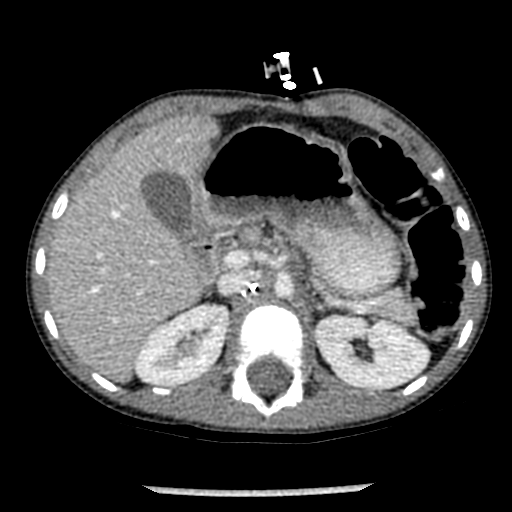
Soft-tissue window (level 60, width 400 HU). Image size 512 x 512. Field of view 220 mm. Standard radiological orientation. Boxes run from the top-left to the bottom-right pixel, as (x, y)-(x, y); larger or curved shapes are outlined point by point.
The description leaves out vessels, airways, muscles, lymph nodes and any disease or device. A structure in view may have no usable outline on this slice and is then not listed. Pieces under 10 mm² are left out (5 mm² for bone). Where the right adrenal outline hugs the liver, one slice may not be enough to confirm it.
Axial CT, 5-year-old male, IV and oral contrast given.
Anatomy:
Spinal canal: outline (265, 359) (270, 359) (279, 363) (287, 372) (288, 381) (287, 385) (283, 390) (273, 393) (266, 393) (258, 392) (254, 389) (250, 378) (250, 370) (256, 364)
Liver: outline (202, 116) (216, 121) (217, 132) (198, 173) (190, 177) (155, 168) (144, 172) (137, 183) (138, 195) (147, 213) (201, 272) (198, 298) (168, 314) (150, 331) (137, 349) (129, 369) (130, 377) (120, 381) (85, 361) (60, 330) (50, 279) (56, 233) (73, 199) (123, 143) (165, 120)
Gallbladder: outline (153, 172) (170, 173) (187, 181) (192, 206) (191, 228) (188, 233) (177, 234) (167, 229) (145, 203) (140, 189) (141, 179) (146, 174)
Stomach: outline (252, 121) (296, 126) (345, 146) (348, 168) (356, 186) (399, 245) (401, 269) (396, 282) (365, 297) (343, 295) (325, 280) (313, 259) (293, 238) (266, 217) (259, 217) (239, 223) (234, 233) (219, 234) (215, 238) (217, 270) (210, 289) (203, 293) (204, 272) (180, 242) (195, 227) (194, 186) (218, 142)
Pancreas: outline (315, 278) (318, 278) (324, 288) (328, 292) (334, 294) (341, 301) (364, 301) (394, 289) (399, 289) (412, 305) (415, 320) (413, 323) (407, 324) (378, 313) (352, 311) (340, 305) (330, 303) (313, 283) (312, 281)
Large intestine: outline (370, 132) (399, 141) (451, 202) (465, 251) (467, 284) (459, 325) (454, 334) (444, 341) (432, 341) (415, 332) (417, 314) (407, 289) (402, 237) (360, 186) (350, 166) (348, 142) (355, 136)
Left adrenal gland: (307, 293)-(324, 311)
Right kidney: outline (204, 304) (221, 306) (228, 311) (223, 339) (213, 363) (203, 373) (185, 383) (166, 385) (143, 381) (138, 375) (136, 364) (148, 338) (164, 324)
Left kidney: outline (336, 315) (364, 319) (369, 327) (383, 320) (406, 329) (429, 349) (426, 366) (410, 379) (386, 389) (369, 389) (348, 383) (333, 370) (315, 339) (320, 321)
Bones: (35, 248)-(45, 274); (44, 311)-(57, 337); (52, 194)-(67, 218); (92, 373)-(116, 391); (154, 388)-(167, 393); outline (264, 305) (274, 305) (291, 312) (297, 318) (302, 335) (299, 356) (301, 363) (298, 367) (303, 379) (302, 398) (294, 406) (284, 406) (269, 415) (259, 411) (251, 403) (235, 399) (232, 395) (234, 372) (241, 362) (238, 357) (243, 352) (240, 342) (242, 325) (252, 310) with a hole (270, 352) (294, 369) (294, 379) (287, 392) (268, 408) (251, 391) (245, 369) (257, 357); (403, 376)-(426, 394); (433, 170)-(443, 180); (456, 207)-(469, 230); (458, 320)-(472, 347); (471, 261)-(481, 285)
Skin surface: outline (192, 88) (268, 89) (284, 96) (313, 88) (357, 90) (401, 112) (445, 156) (464, 186) (483, 230) (491, 266) (491, 301) (485, 325) (470, 355) (454, 376) (430, 398) (391, 419) (328, 433) (286, 436) (218, 433) (151, 423) (118, 413) (82, 391) (56, 365) (36, 331) (26, 295) (26, 257) (37, 216) (58, 179) (110, 124) (154, 96)